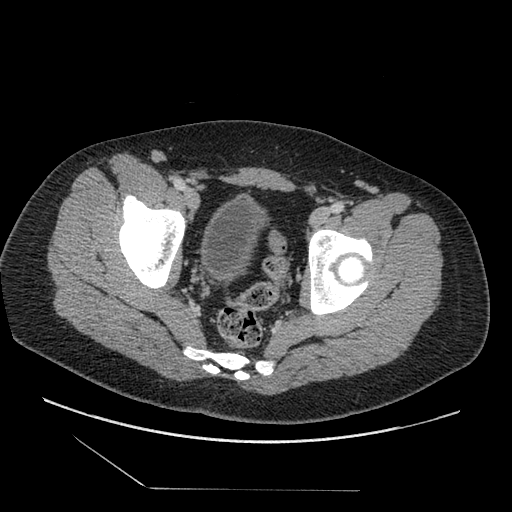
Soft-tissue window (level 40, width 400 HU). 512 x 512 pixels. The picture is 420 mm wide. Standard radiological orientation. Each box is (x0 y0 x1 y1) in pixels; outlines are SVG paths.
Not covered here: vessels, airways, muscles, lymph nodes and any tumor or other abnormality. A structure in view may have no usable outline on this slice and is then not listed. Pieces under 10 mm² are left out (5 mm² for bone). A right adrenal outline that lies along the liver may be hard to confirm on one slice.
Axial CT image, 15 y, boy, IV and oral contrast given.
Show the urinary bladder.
Outline M240 193L251 196L267 212L272 221L258 231L248 266L235 277L216 279L202 265L200 253L202 238L215 210Z; 27.3 cm².
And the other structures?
- Large intestine: outline M273 229L277 230L287 242L285 251L287 268L283 284L277 297L269 305L260 308L230 301L232 297L255 284L261 282L270 283L272 281L270 276L263 270L261 264L264 257L272 251L267 237L269 232Z; 12.8 cm²
- Rectum: (216 305 262 349); 11.0 cm²
- Left femoral head: (340 258 363 280); 3.0 cm²
- Other bones: outline M129 195L150 209L177 211L184 220L183 235L172 260L168 277L162 286L156 288L141 282L121 251L119 231L124 223V200Z; outline M188 347L195 350H205L215 354H238L246 358L248 361L236 369H231L221 365L211 357H205L203 359H193L187 356L184 353V351Z; (203 364 219 374); (234 371 249 379); (256 361 272 375); outline M326 229L351 238L364 239L371 248L372 256L371 260H367L357 252H347L340 254L329 265L328 269L340 284L356 286L367 282V285L344 308L334 312L316 314L310 305L309 244L316 232Z
- Skin surface: outline M214 120H255L315 130L412 174L446 194L459 207L471 227L487 281L489 325L477 356L466 366L425 389L377 409L314 423L261 425L172 411L135 401L21 345L12 332L2 295L0 253L21 211L43 180L66 158L93 144Z